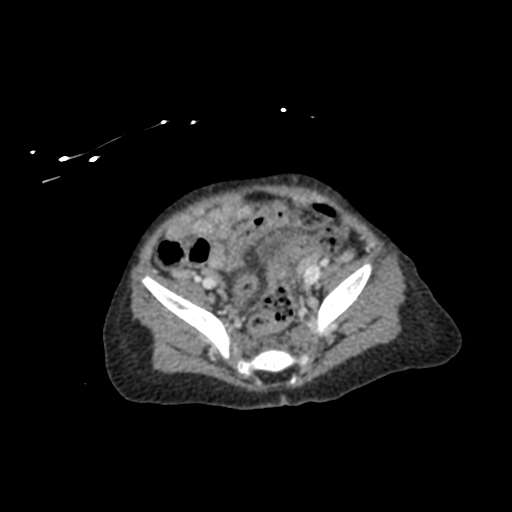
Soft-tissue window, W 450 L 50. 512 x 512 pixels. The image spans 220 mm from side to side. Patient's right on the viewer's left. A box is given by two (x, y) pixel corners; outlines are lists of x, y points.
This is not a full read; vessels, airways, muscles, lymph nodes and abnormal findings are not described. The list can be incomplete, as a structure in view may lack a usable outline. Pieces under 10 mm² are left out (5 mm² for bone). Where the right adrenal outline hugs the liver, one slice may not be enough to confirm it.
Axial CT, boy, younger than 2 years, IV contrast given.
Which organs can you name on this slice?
Small intestine, rectum, urinary bladder and large intestine.
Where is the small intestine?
Outline (240, 198) (246, 201) (286, 200) (294, 230) (281, 228) (273, 231) (261, 243) (254, 243) (243, 256) (245, 265) (265, 287) (255, 302) (243, 307) (233, 300) (230, 279) (225, 271) (207, 266) (167, 271) (154, 258) (158, 240) (177, 219) (208, 204).
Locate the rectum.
At (247, 314)-(283, 342).
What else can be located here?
- Urinary bladder: outline (282, 230) (290, 231) (294, 235) (271, 259) (265, 261) (259, 260) (257, 257) (257, 250) (274, 232)
- Large intestine: outline (293, 199) (319, 200) (335, 207) (338, 211) (337, 224) (347, 229) (348, 241) (342, 250) (332, 257) (317, 249) (302, 255) (294, 262) (296, 313) (285, 328) (272, 315) (260, 312) (258, 305) (266, 291) (266, 267) (296, 236) (292, 222)
- Bones: outline (147, 276) (161, 286) (206, 310) (217, 318) (223, 325) (229, 338) (229, 355) (227, 357) (223, 356) (205, 335) (168, 309) (142, 281); outline (270, 350) (284, 352) (288, 354) (293, 359) (293, 361) (285, 367) (278, 370) (262, 369) (251, 366) (248, 370) (248, 373) (243, 373) (238, 369) (239, 362) (241, 361) (249, 363) (263, 352); (289, 374)-(303, 385); (299, 355)-(308, 365); outline (366, 264) (369, 265) (370, 272) (357, 297) (344, 311) (329, 323) (324, 331) (318, 331) (318, 312) (325, 298) (346, 278)
- Skin surface: outline (273, 173) (297, 173) (323, 182) (384, 232) (413, 263) (454, 322) (459, 335) (455, 352) (437, 365) (394, 373) (337, 398) (311, 404) (235, 409) (204, 404) (145, 403) (126, 397) (108, 374) (103, 334) (110, 302) (138, 241) (154, 219) (184, 194) (221, 180)